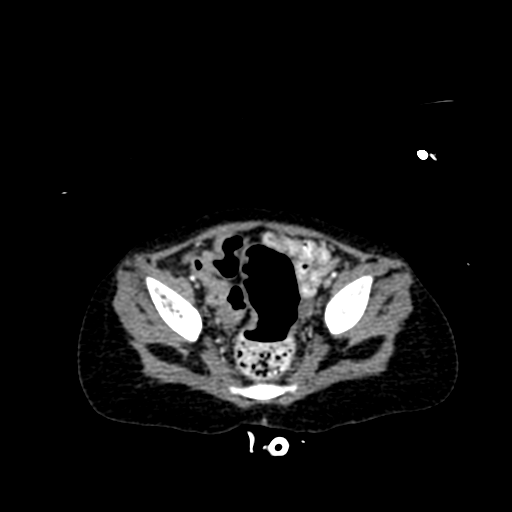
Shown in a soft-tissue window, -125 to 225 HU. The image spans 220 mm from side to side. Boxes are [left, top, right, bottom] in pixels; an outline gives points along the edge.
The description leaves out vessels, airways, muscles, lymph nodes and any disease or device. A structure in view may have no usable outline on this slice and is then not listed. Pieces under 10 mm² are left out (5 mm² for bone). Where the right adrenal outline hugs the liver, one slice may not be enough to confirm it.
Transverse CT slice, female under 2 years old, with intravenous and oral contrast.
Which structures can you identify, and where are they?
- Large bowel: outline 228,233 245,234 251,240 282,250 292,258 302,291 301,314 292,340 276,345 257,345 238,336 245,319 232,332 221,326 216,304 194,274 190,259 206,250 217,236
- Rectum: [233, 338, 296, 381]
- Small bowel: outline 264,230 272,230 296,237 324,240 331,243 337,249 341,259 340,262 324,280 313,297 309,298 304,295 300,273 293,256 286,250 263,241 261,234
- Bone: outline 148,277 157,280 173,290 197,311 201,319 201,328 196,339 193,341 186,339 173,330 162,318 148,289 146,281; outline 259,384 273,385 281,388 295,386 295,388 293,390 286,390 274,397 267,399 257,399 254,397 243,395 239,392 233,392 231,390 231,388 246,389; [325, 276, 371, 334]
- Body surface (skin): outline 234,207 273,208 308,214 380,241 399,253 440,306 451,328 458,368 449,393 425,409 311,433 243,428 202,434 123,423 99,413 86,398 77,369 80,327 96,287 110,269 141,242 203,214